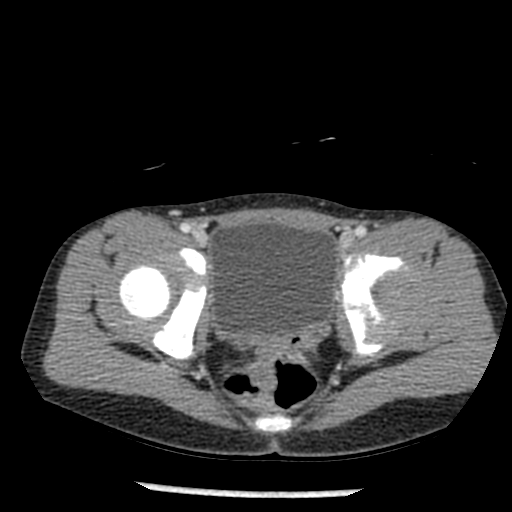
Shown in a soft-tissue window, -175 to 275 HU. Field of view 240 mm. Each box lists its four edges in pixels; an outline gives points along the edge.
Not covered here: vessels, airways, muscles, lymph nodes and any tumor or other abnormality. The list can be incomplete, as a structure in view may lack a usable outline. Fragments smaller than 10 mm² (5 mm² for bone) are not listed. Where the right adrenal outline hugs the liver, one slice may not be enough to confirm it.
Axial CT, female aged 7, with intravenous and oral contrast.
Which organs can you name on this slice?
Urinary bladder, rectum and right femoral head.
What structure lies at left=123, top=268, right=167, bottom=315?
Right femoral head.
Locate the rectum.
Outline (272, 347) (279, 347) (293, 354) (316, 375) (321, 386) (313, 399) (288, 411) (270, 412) (241, 405) (221, 391) (219, 384) (227, 370) (254, 364) (265, 350).
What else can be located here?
- Urinary bladder: outline (262, 220) (314, 226) (335, 236) (338, 265) (331, 318) (319, 327) (269, 338) (218, 335) (210, 315) (210, 234) (225, 226)
- Other bones: left=120, top=294, right=134, bottom=314; outline (201, 286) (205, 287) (206, 294) (192, 335) (192, 352) (187, 357) (176, 358) (154, 344) (154, 335) (162, 330) (163, 326) (170, 319) (184, 291) (189, 289) (196, 292) (197, 288); left=180, top=248, right=205, bottom=274; left=256, top=416, right=290, bottom=430; outline (366, 254) (397, 257) (402, 262) (396, 269) (385, 271) (369, 288) (373, 304) (382, 318) (377, 323) (374, 323) (375, 318) (370, 316) (368, 311) (365, 312) (366, 329) (363, 342) (365, 344) (381, 345) (377, 351) (371, 354) (362, 354) (356, 350) (356, 342) (345, 313) (342, 293) (342, 284) (346, 272) (357, 263) (359, 257) (363, 260)
- Skin surface: outline (263, 192) (300, 194) (359, 208) (416, 212) (457, 230) (483, 253) (503, 292) (505, 310) (485, 368) (466, 400) (444, 426) (400, 445) (350, 457) (207, 455) (128, 435) (68, 411) (42, 394) (26, 366) (23, 341) (50, 262) (74, 232) (94, 220) (127, 208) (183, 204)